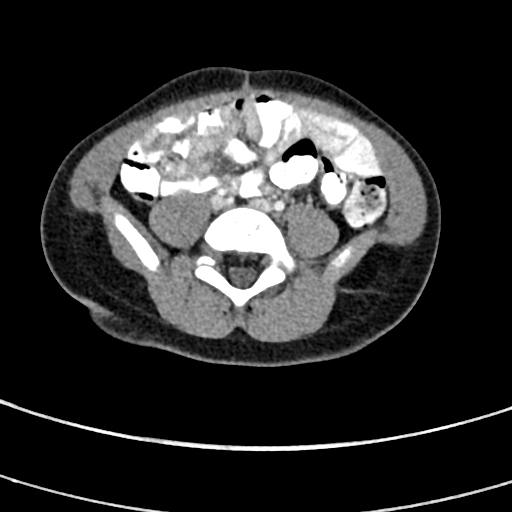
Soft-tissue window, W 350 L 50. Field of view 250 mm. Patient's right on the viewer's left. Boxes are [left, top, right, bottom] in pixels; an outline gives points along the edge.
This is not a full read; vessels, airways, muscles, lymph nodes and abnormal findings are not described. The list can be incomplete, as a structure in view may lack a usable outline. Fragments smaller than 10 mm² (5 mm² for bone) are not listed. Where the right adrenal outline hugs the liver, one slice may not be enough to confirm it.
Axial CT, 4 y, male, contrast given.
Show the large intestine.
At [131, 191, 156, 204]; outline 306,136 312,138 321,151 330,154 341,171 357,177 386,178 387,206 376,221 361,227 351,227 342,214 342,207 331,206 326,202 315,176 306,184 287,190 270,179 270,168 281,153 291,142; 12.8 cm².
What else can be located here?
Small intestine: outline 261,92 327,114 358,130 370,142 381,173 349,173 341,169 334,155 320,148 311,135 299,135 287,143 267,169 267,178 274,188 268,194 241,197 218,185 196,193 160,196 142,189 130,191 125,187 121,179 124,156 136,139 155,122 173,114; 39.1 cm²
Bones: outline 116,215 123,216 147,242 158,260 158,263 154,270 150,269 143,263 132,245 117,227 115,223; outline 235,208 251,208 265,214 279,230 293,262 292,267 288,268 279,261 276,266 284,273 284,278 251,296 241,305 237,305 220,289 199,278 195,273 199,266 198,260 207,256 214,261 210,266 232,287 244,290 250,288 272,264 273,258 268,253 236,249 218,250 207,242 205,234 210,225 222,214; [334, 249, 349, 265]
Skin surface: outline 208,66 288,69 327,80 356,97 394,127 427,166 440,204 440,233 433,267 411,310 371,344 336,359 297,365 259,367 199,361 113,336 54,277 42,248 40,222 46,194 64,158 84,137 158,86 185,72